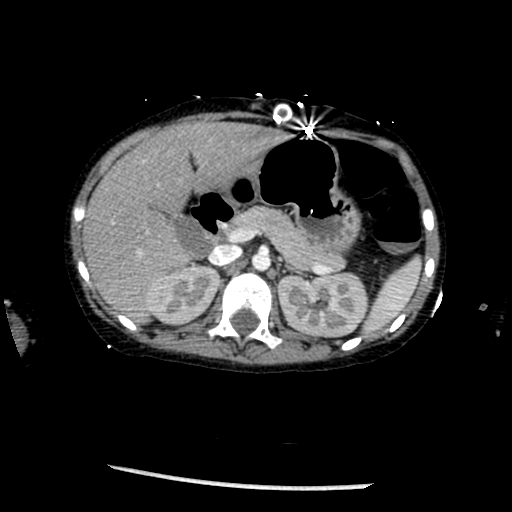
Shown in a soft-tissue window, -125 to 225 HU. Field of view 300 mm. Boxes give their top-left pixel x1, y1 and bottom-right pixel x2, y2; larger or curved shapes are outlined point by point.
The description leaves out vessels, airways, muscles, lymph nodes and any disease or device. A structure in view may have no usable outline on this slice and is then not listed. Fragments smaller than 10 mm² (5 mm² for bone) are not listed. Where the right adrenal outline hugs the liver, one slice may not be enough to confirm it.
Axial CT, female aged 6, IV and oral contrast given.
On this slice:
The spinal canal is at outline [242, 308, 248, 308, 254, 311, 259, 319, 258, 324, 249, 333, 244, 335, 240, 334, 231, 323, 233, 316]. The liver is at outline [192, 122, 262, 126, 293, 135, 275, 142, 260, 157, 255, 165, 255, 183, 247, 176, 237, 177, 231, 182, 229, 194, 241, 205, 239, 208, 219, 190, 194, 191, 184, 206, 170, 217, 173, 233, 192, 260, 156, 275, 146, 284, 143, 298, 152, 320, 140, 325, 107, 302, 88, 267, 82, 232, 90, 196, 107, 172, 151, 135, 168, 126]. Gallbladder at outline [179, 214, 185, 214, 190, 217, 213, 241, 215, 246, 204, 256, 196, 258, 173, 229, 171, 223, 172, 217]. The spleen is at outline [416, 255, 421, 256, 422, 259, 421, 272, 415, 289, 404, 307, 385, 325, 373, 331, 360, 333, 361, 325, 386, 279, 395, 269]. Stomach: outline [240, 179, 248, 180, 253, 191, 253, 197, 249, 201, 244, 203, 237, 200, 232, 195, 231, 192, 233, 185]; outline [295, 137, 318, 139, 329, 146, 336, 163, 337, 190, 353, 200, 361, 211, 358, 235, 347, 251, 315, 247, 299, 227, 292, 204, 275, 206, 260, 198, 257, 175, 262, 160, 273, 147]. The pancreas is at outline [255, 205, 284, 211, 313, 248, 339, 255, 346, 261, 345, 265, 339, 270, 333, 270, 323, 264, 315, 264, 309, 271, 300, 270, 284, 258, 259, 228, 242, 225, 226, 233, 225, 229, 239, 212]. Duodenum: outline [209, 192, 220, 194, 223, 199, 233, 208, 234, 212, 232, 218, 225, 223, 218, 232, 213, 234, 208, 232, 193, 217, 190, 212, 190, 208, 198, 203, 198, 198, 202, 194]. Large intestine at outline [347, 140, 363, 140, 373, 144, 392, 155, 402, 166, 420, 202, 421, 238, 412, 251, 393, 254, 375, 241, 372, 221, 364, 207, 365, 200, 350, 194, 343, 186, 338, 147, 341, 141]. The right kidney is at outline [194, 266, 209, 267, 217, 272, 219, 282, 215, 294, 204, 311, 196, 317, 180, 324, 166, 323, 149, 309, 146, 300, 147, 288, 156, 278, 164, 274]. Left kidney: outline [348, 273, 359, 280, 367, 299, 365, 314, 352, 331, 334, 337, 317, 336, 298, 331, 288, 323, 277, 289, 283, 277, 294, 275, 311, 281, 323, 276]. Bones at x1=74 y1=209 x2=83 y2=220; x1=79 y1=262 x2=88 y2=280; x1=118 y1=315 x2=135 y2=329; outline [243, 274, 257, 276, 269, 289, 271, 297, 267, 317, 267, 330, 275, 339, 280, 340, 273, 347, 264, 341, 250, 336, 260, 323, 258, 315, 250, 304, 242, 305, 228, 318, 237, 334, 236, 336, 222, 336, 218, 333, 211, 335, 209, 332, 220, 323, 222, 318, 224, 291, 235, 277]; x1=342 y1=338 x2=360 y2=349; x1=389 y1=315 x2=404 y2=331; x1=423 y1=210 x2=433 y2=229; x1=425 y1=259 x2=434 y2=276. Skin surface at outline [8, 290, 18, 292, 29, 303, 41, 326, 43, 334, 41, 349, 31, 359, 23, 356, 14, 339, 4, 301, 1, 297]; outline [202, 96, 265, 96, 331, 106, 388, 128, 409, 147, 423, 167, 439, 201, 445, 222, 447, 255, 439, 304, 406, 343, 373, 361, 338, 369, 239, 373, 128, 355, 100, 338, 80, 308, 64, 261, 64, 219, 72, 189, 90, 157, 107, 140, 157, 112]; outline [504, 299, 506, 299, 507, 301, 504, 308, 502, 323, 497, 339, 492, 344, 488, 339, 489, 320, 494, 309].